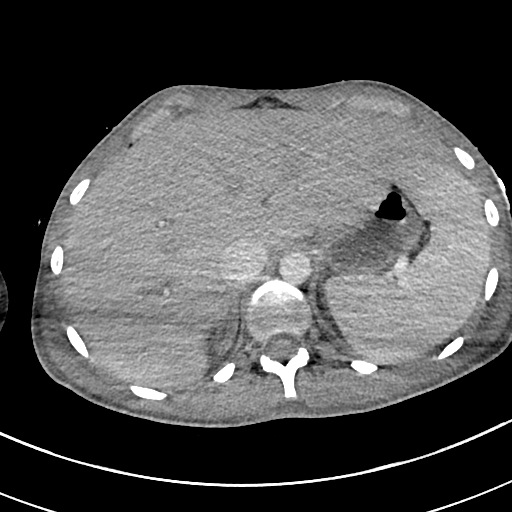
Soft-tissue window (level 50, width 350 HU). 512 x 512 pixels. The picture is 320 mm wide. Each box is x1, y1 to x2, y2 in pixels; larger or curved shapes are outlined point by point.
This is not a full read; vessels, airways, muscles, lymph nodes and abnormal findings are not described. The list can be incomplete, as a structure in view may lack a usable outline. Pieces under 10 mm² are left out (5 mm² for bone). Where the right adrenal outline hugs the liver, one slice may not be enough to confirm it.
Axial CT, 16-year-old boy, with contrast.
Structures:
| Label | Position |
|---|---|
| Liver | outline [232, 110, 347, 112, 400, 118, 430, 133, 453, 161, 416, 159, 411, 164, 409, 175, 391, 183, 355, 225, 332, 235, 299, 240, 276, 249, 253, 279, 224, 294, 219, 315, 205, 339, 207, 368, 200, 377, 173, 387, 134, 383, 105, 367, 93, 355, 70, 315, 64, 290, 64, 256, 71, 223, 98, 176, 142, 137, 180, 116]; about 231.1 cm² on this slice |
| Right adrenal gland | outline [233, 291, 236, 291, 239, 294, 239, 313, 237, 330, 235, 337, 227, 351, 223, 355, 219, 355, 213, 348, 213, 342, 218, 329, 225, 297, 230, 292]; about 4.3 cm² on this slice |
| Spinal canal | outline [279, 333, 289, 334, 292, 336, 295, 343, 293, 353, 287, 359, 283, 360, 273, 357, 268, 350, 268, 341, 272, 336] |
| Spleen | outline [419, 161, 439, 162, 453, 168, 478, 191, 488, 236, 485, 274, 475, 305, 454, 330, 413, 359, 395, 363, 376, 362, 355, 349, 341, 331, 328, 305, 324, 284, 340, 276, 395, 278, 405, 273, 430, 243, 431, 222, 413, 201, 413, 169]; about 68.0 cm² on this slice |
| Stomach | outline [391, 187, 399, 189, 405, 195, 423, 221, 424, 232, 414, 249, 399, 262, 376, 274, 343, 274, 329, 270, 326, 253, 330, 245, 339, 236, 357, 226]; about 20.4 cm² on this slice |
| Skeleton | outline [57, 247, 60, 247, 62, 250, 63, 260, 61, 269, 58, 273, 55, 273, 52, 270, 50, 262, 52, 254]; outline [69, 327, 73, 328, 80, 337, 87, 351, 87, 356, 80, 353, 71, 343, 67, 334, 67, 329]; outline [83, 180, 88, 180, 88, 185, 80, 199, 73, 204, 70, 201, 70, 195, 75, 187]; outline [132, 386, 149, 388, 161, 392, 165, 395, 161, 399, 144, 398, 135, 394, 131, 389]; x1=214 y1=363 x2=234 y2=382; outline [271, 280, 279, 280, 290, 284, 301, 293, 301, 298, 299, 299, 296, 297, 289, 297, 285, 300, 281, 299, 278, 301, 274, 301, 271, 299, 270, 291, 260, 296, 256, 303, 252, 303, 252, 297, 255, 291, 266, 282]; outline [300, 348, 304, 348, 306, 350, 308, 357, 305, 364, 295, 371, 293, 378, 295, 395, 287, 397, 284, 394, 284, 386, 281, 378, 276, 373, 266, 371, 263, 368, 260, 359, 262, 356, 266, 356, 271, 360, 285, 366, 297, 354]; x1=352 y1=360 x2=376 y2=373; x1=439 y1=337 x2=463 y2=358; x1=455 y1=148 x2=473 y2=168; outline [487, 200, 490, 200, 497, 210, 498, 220, 495, 225, 492, 225, 487, 220, 486, 217, 484, 205]; outline [493, 268, 497, 272, 497, 282, 493, 292, 487, 299, 485, 296, 485, 284, 488, 274] |
| Outer skin contour | x1=1 y1=279 x2=8 y2=323; outline [343, 80, 379, 81, 416, 97, 450, 122, 479, 151, 501, 180, 511, 204, 510, 346, 474, 372, 390, 407, 337, 417, 286, 417, 223, 429, 165, 425, 122, 415, 87, 401, 55, 381, 40, 363, 31, 334, 32, 301, 44, 229, 66, 182, 102, 138, 141, 102, 171, 86, 301, 88] |